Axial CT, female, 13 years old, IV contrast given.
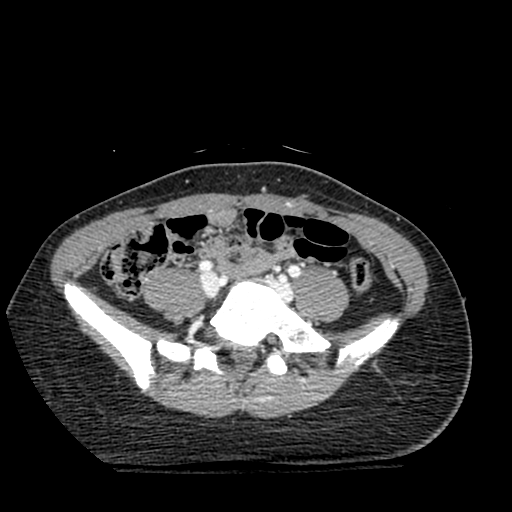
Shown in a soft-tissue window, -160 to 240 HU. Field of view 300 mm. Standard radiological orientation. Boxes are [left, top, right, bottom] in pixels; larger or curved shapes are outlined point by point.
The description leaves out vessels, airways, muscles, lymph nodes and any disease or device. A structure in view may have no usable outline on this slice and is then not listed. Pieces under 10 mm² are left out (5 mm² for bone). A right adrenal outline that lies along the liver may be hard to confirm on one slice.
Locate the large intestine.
Outline 152,221 163,223 167,229 170,246 169,263 164,267 156,267 146,274 142,293 137,299 122,300 100,275 98,271 100,257 115,240 136,226; [227, 252, 241, 263]; [349, 255, 373, 296].
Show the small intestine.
Outline 245,206 333,222 350,235 348,252 334,262 306,261 295,256 276,261 262,273 244,277 220,273 213,257 201,259 190,253 183,259 183,265 173,263 165,223 167,218 235,208 237,213 230,224 210,224 194,236 196,245 202,248 209,238 239,234 with a hole 230,250 240,253 240,264 226,259.
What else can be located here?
- Skeleton: outline 66,284 79,288 114,321 151,344 150,364 153,368 153,373 149,375 149,384 145,389 136,382 133,370 115,346 71,306 64,292; [157, 339, 189, 361]; [194, 346, 221, 373]; outline 243,281 273,289 292,311 327,340 329,346 323,351 287,352 283,349 280,337 271,331 256,345 251,346 237,344 222,337 210,320 232,290; [267, 353, 286, 374]; outline 388,319 390,321 396,321 397,325 390,337 380,347 371,353 369,352 367,357 357,365 355,362 359,358 352,358 349,354 340,363 338,363 339,352 342,348 363,338 385,320
- Outer skin contour: outline 258,161 292,162 328,174 404,216 425,233 445,259 465,299 472,346 471,376 465,396 453,418 436,437 420,449 400,457 390,467 278,473 264,471 254,463 228,461 217,463 205,473 119,471 83,445 40,394 16,346 7,315 8,303 40,245 71,216 185,166